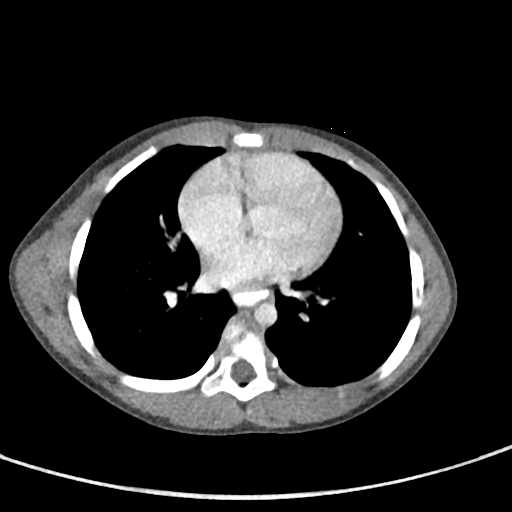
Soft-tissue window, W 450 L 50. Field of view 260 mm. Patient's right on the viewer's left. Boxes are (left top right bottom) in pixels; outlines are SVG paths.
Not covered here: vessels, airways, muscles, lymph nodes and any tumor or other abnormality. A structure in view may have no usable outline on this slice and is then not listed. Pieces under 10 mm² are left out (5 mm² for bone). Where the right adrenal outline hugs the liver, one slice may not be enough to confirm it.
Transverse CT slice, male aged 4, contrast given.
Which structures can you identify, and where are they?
Spinal canal: (230 360 255 383)
Right lung: outline M177 147L218 148L220 151L197 165L183 182L175 208L179 227L171 233L163 214L157 216L167 254L173 256L185 237L199 263L193 281L185 279L163 290L161 295L167 305L165 311L199 294H222L234 311L223 325L217 344L196 371L183 377H143L117 366L96 344L82 311L78 274L92 223L106 197L146 161Z; 56.5 cm²
Left lung: outline M313 154L350 168L373 185L397 226L409 263L411 307L394 347L366 375L333 385H307L297 381L282 368L266 341V331L278 320V295L299 303L297 317L304 324L310 322L311 304L325 308L339 298L325 293L320 284L313 289L301 285L333 257L345 224L340 194L329 177L313 162L310 157Z; 46.3 cm²
Heart: outline M234 150L275 151L300 158L317 171L336 195L341 213L339 233L323 261L308 274L231 289L205 270L180 218V199L188 181L203 165Z; 45.1 cm²
Esophagus: (231 287 272 308); 1.7 cm²
Bones: outline M71 295L76 298L83 319L90 333L92 340L91 348L93 354L90 353L82 345L74 331L68 311V302Z; outline M87 220L89 221V228L85 238L81 256L72 276L70 274L69 267L71 247L78 231Z; outline M151 147L155 149L154 153L143 160L117 181L109 190L106 191L105 189L108 182L122 167Z; outline M212 355L214 357V363L212 368L195 385L187 389L174 392H147L130 387L122 381V378L124 376L150 380H178L186 378L199 371Z; outline M249 332L261 342L265 358L266 375L274 384L273 388L263 391L248 400L238 399L234 395L222 390L212 395H206L202 391V385L206 378L217 371L223 358L234 354L232 345L241 341Z with a hole M239 357L246 359L253 366L257 374V377L243 388H240L230 377L231 365Z; (226 325 241 339); (234 133 262 146); outline M376 182L385 187L393 196L400 211L407 230V234H404L400 228L396 218L381 194Z; outline M416 316L419 317L420 322L413 343L408 352L393 370L386 376L381 378L380 369L395 349L410 321Z; (410 250 423 306)
Skin surface: outline M190 116L293 123L336 134L378 158L417 202L451 264L456 305L451 322L436 348L420 369L395 392L351 419L314 431L249 435L181 433L146 423L112 405L63 369L33 335L16 306L9 283L10 263L22 239L76 178L110 148L145 128Z